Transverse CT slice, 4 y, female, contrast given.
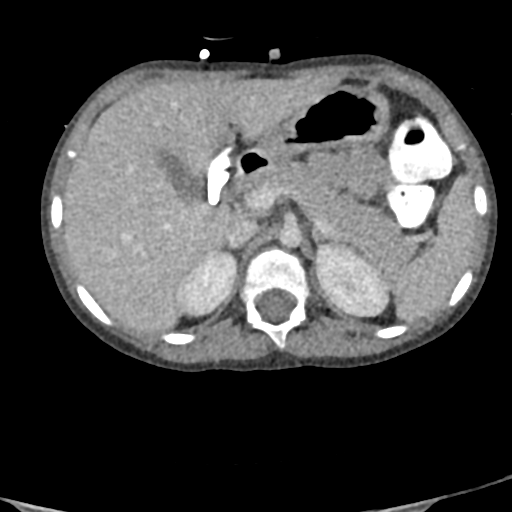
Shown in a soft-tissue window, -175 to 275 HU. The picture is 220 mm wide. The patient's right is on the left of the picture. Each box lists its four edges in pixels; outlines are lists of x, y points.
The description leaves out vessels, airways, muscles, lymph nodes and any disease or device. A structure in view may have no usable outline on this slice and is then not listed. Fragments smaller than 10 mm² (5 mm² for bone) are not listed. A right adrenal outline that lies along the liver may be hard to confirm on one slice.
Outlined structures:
Liver: outline (324, 73) (344, 73) (345, 76) (287, 116) (260, 140) (250, 144) (234, 141) (227, 145) (209, 161) (204, 173) (171, 150) (163, 146) (155, 148) (153, 162) (183, 204) (206, 202) (211, 206) (229, 206) (225, 239) (221, 248) (202, 253) (180, 279) (173, 293) (179, 320) (166, 333) (147, 335) (109, 315) (76, 276) (64, 231) (67, 179) (92, 127) (102, 114) (125, 95) (150, 85); area 62.1 cm². The gallbladder is at outline (159, 148) (163, 148) (171, 152) (201, 175) (206, 188) (204, 199) (195, 203) (186, 203) (180, 198) (171, 181) (159, 169) (156, 163) (156, 151); area 2.9 cm². Right kidney: outline (212, 250) (224, 250) (234, 256) (236, 275) (233, 285) (224, 300) (212, 312) (195, 317) (184, 316) (178, 311) (175, 304) (176, 290) (194, 263) (205, 253); area 5.5 cm². Large bowel at outline (235, 143) (244, 144) (245, 147) (236, 155) (234, 159) (235, 171) (221, 187) (219, 191) (218, 202) (212, 204) (207, 200) (208, 190) (206, 183) (206, 173) (210, 163) (221, 152); outline (419, 115) (427, 116) (447, 142) (451, 151) (452, 169) (447, 176) (428, 182) (435, 189) (429, 215) (422, 225) (407, 229) (398, 223) (385, 199) (385, 195) (396, 182) (388, 165) (388, 148) (397, 126) (403, 120); area 11.8 cm². Duodenum at outline (249, 148) (258, 148) (263, 150) (271, 158) (274, 164) (271, 167) (256, 171) (246, 176) (242, 180) (241, 188) (243, 192) (243, 197) (239, 201) (221, 201) (220, 196) (223, 187) (237, 170) (237, 157); area 2.4 cm². Pancreas at outline (292, 162) (300, 164) (325, 186) (360, 204) (376, 207) (406, 240) (417, 244) (414, 254) (391, 288) (371, 262) (351, 246) (342, 243) (326, 222) (307, 215) (299, 199) (298, 188) (272, 180) (250, 191) (244, 190) (246, 178); area 11.8 cm². Vertebral canal at left=255, top=289, right=296, bottom=324. Stomach: outline (342, 84) (372, 89) (384, 95) (389, 106) (389, 121) (382, 141) (314, 149) (281, 163) (276, 163) (266, 150) (257, 146) (292, 114); area 11.4 cm². Small bowel: outline (346, 147) (375, 148) (386, 163) (393, 185) (373, 197) (359, 200) (329, 186) (310, 171) (308, 159) (311, 153); area 6.2 cm². The left adrenal is at left=312, top=225, right=325, bottom=243. Left kidney at outline (322, 244) (346, 246) (372, 265) (389, 291) (389, 299) (380, 314) (352, 315) (338, 308) (328, 298) (316, 273) (316, 254) (318, 247); area 7.2 cm². Spleen at outline (460, 175) (469, 180) (473, 198) (475, 241) (469, 263) (441, 305) (426, 315) (401, 320) (395, 311) (397, 280) (413, 260) (425, 255) (434, 244) (438, 234) (438, 214); area 11.1 cm². The bone is at left=51, top=196, right=62, bottom=227; outline (78, 286) (82, 286) (92, 297) (108, 318) (110, 323) (103, 322) (88, 309) (78, 294); left=163, top=333, right=193, bottom=344; outline (274, 249) (297, 259) (303, 270) (307, 292) (303, 303) (304, 319) (286, 332) (282, 347) (267, 332) (254, 327) (248, 321) (244, 293) (248, 284) (248, 269) (252, 261) (260, 254) with a hole (273, 286) (290, 291) (298, 299) (298, 304) (290, 314) (290, 318) (277, 326) (263, 322) (253, 305) (253, 298) (256, 294); left=377, top=326, right=405, bottom=338; left=449, top=272, right=471, bottom=305; left=474, top=186, right=486, bottom=214. Body surface (skin): outline (328, 54) (375, 54) (424, 74) (451, 101) (479, 143) (495, 189) (497, 231) (483, 284) (461, 318) (438, 337) (414, 349) (357, 367) (180, 371) (127, 355) (97, 337) (64, 300) (48, 264) (40, 227) (42, 186) (48, 164) (60, 135) (82, 103) (115, 74) (152, 60) (256, 60) (286, 64).